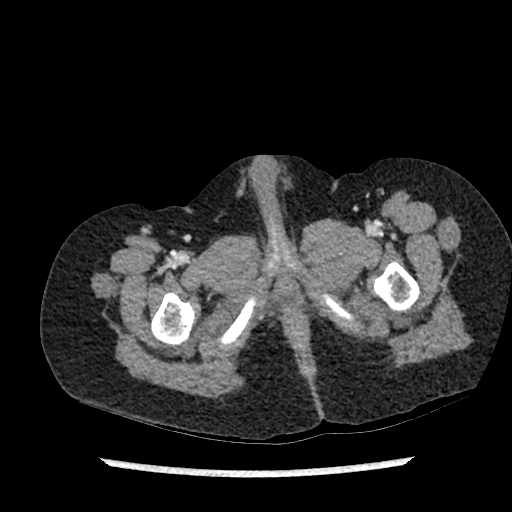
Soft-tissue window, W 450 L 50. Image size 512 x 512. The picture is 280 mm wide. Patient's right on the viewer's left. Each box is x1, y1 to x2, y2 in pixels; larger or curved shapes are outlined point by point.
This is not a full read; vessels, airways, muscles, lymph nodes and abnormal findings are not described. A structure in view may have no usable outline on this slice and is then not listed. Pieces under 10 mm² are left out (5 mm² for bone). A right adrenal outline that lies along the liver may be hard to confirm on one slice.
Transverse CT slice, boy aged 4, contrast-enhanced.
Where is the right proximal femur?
Outline [168, 293, 176, 295, 184, 303, 188, 304, 193, 310, 193, 319, 187, 336, 174, 343, 160, 339, 155, 335, 151, 327, 152, 320, 164, 297].
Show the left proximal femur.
Outline [391, 262, 396, 262, 399, 264, 414, 280, 418, 287, 417, 298, 409, 306, 403, 309, 394, 309, 391, 307, 384, 298, 374, 290, 373, 287, 374, 281, 384, 273].
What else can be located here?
Other bones: outline [250, 299, 253, 299, 255, 303, 252, 307, 252, 312, 244, 328, 233, 341, 229, 343, 223, 343, 221, 340, 222, 337]; outline [325, 295, 332, 299, 348, 313, 350, 317, 348, 319, 334, 311, 326, 303, 326, 299, 324, 296]
Outer skin contour: outline [258, 155, 294, 156, 333, 174, 356, 172, 387, 158, 415, 158, 455, 171, 479, 191, 510, 232, 510, 299, 487, 363, 471, 387, 407, 413, 371, 423, 323, 425, 303, 433, 267, 439, 224, 437, 151, 425, 86, 405, 65, 392, 44, 353, 40, 313, 50, 269, 66, 238, 91, 216, 115, 206, 137, 204, 163, 208, 182, 204, 229, 165]